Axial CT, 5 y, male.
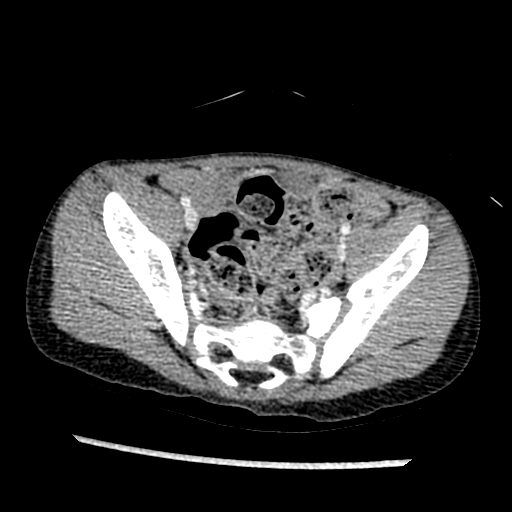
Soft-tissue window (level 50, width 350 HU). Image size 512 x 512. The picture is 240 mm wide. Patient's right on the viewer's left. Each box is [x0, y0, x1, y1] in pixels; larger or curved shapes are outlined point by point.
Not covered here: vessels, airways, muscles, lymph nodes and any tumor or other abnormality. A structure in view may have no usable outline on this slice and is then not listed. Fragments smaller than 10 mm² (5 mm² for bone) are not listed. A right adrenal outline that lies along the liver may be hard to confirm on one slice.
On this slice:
[{"structure": "large intestine", "location": ["outline 186,167 271,168 344,180 379,194 391,210 374,223 345,221 340,225 337,252 341,277 333,285 310,287 300,295 301,312 295,324 270,318 215,323 206,312 188,250 188,241 200,221 200,214 187,193 174,195 159,182 165,171"]},
{"structure": "skeleton", "location": ["outline 111,192 124,200 136,217 171,253 187,312 188,326 184,344 168,330 106,233 103,205", "[190, 293, 200, 319]", "outline 255,320 269,322 287,336 306,336 315,345 315,354 308,370 302,373 296,371 294,363 285,352 276,353 267,361 244,361 237,358 227,345 213,340 206,345 209,361 215,365 225,362 235,364 235,367 230,367 227,371 237,384 227,384 212,370 196,362 204,355 198,351 194,343 194,332 198,325 203,324 230,332 236,327", "[260, 367, 286, 388]", "[306, 297, 341, 338]", "outline 419,224 428,231 427,251 422,266 387,305 347,359 333,374 325,377 320,367 325,341 352,307 346,296 350,287 382,263"]},
{"structure": "outer skin contour", "location": ["outline 231,151 283,153 322,160 425,193 447,208 469,244 480,290 477,341 467,364 452,382 438,392 406,405 355,419 316,422 261,416 196,399 108,383 59,364 41,352 27,324 26,283 42,226 66,186 85,169 106,160 170,158"]}]